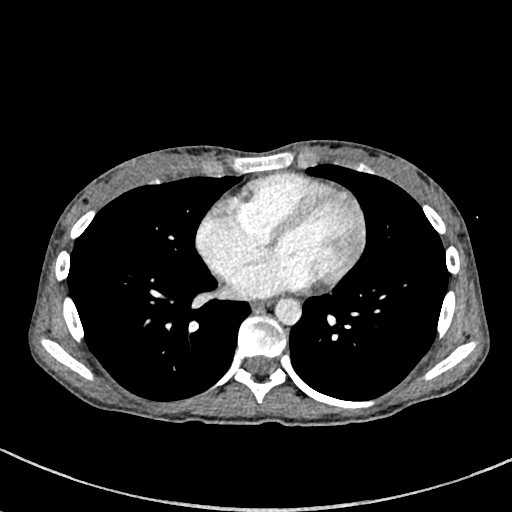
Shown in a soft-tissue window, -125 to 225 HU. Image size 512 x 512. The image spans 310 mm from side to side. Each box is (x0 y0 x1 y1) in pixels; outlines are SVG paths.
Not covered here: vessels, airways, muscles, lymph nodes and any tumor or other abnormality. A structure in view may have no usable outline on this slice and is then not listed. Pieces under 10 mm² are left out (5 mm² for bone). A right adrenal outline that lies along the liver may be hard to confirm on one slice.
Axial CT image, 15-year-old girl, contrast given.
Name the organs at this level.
Right breast, right lung, heart, vertebral canal, esophagus, left lung and left breast.
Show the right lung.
Outline M225 176H231L237 182L207 208L193 238V248L216 285L212 289L198 291L188 303L152 287L147 292L152 298L170 304L188 305L191 312L211 300L246 303L249 312L237 328L233 356L223 374L198 393L163 400L137 395L110 374L86 342L84 326L68 284L74 245L107 204L135 188L159 186L187 178Z with a hole M190 319L200 324V328L190 335L191 353L187 342Z with a hole M167 321L173 322L169 333L163 326Z; area 97.0 cm².
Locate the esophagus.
At (250 299 265 312).
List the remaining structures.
Right breast: outline M162 153L185 154L196 159L198 164L194 169L182 173L152 175L144 182L121 191L85 210L69 226L60 227L61 221L73 201L100 176L133 158Z; area 11.7 cm²
Heart: outline M272 170H293L346 189L361 211L363 247L345 273L325 290L235 298L223 290L198 251L196 235L218 199L251 174Z; area 62.1 cm²
Vertebral canal: (249 358 272 378)
Left lung: outline M322 164L377 176L398 186L417 203L437 233L445 253L447 285L429 348L397 384L370 399H341L311 387L296 372L290 355V332L302 317L304 303L325 294L330 296L361 259L366 247V218L358 198L341 183L308 171Z with a hole M328 313L336 317V326L330 328L327 325L325 316Z; area 80.1 cm²
Left breast: outline M374 157L391 158L409 168L441 197L453 214L456 225H450L431 205L398 180L374 167L370 163V159Z; area 5.6 cm²
Bone: outline M43 340H49L56 343L72 358L83 365L91 374V378L89 379L84 377L56 359L45 348L42 343Z; (55 251 69 280); outline M66 298L70 299L73 303L81 324L83 334L79 340L74 338L65 322L63 315V304Z; outline M90 211L93 212L91 220L82 232L73 238L70 235L71 229L81 217Z; (153 179 159 183); outline M253 317L273 320L285 336V344L277 355L272 357L263 354L245 355L240 359L237 367L249 373L250 379L253 382L260 384L270 382V376L278 369L284 373V380L271 387L264 394L260 403L254 393L244 383L235 378V373L222 384H217L231 368L234 357L239 349L238 337L240 327L244 321Z; (235 154 291 171); outline M285 355L288 357L290 365L296 375L313 390L338 400L349 402L372 403L364 407L346 408L318 401L308 395L294 382L282 365L281 359Z; (358 164 372 173); outline M424 206H428L431 208L440 217L445 226V231L443 233H440L432 225L424 212Z; outline M471 342L474 344V346L465 357L450 368L434 377L430 379L426 378V374L430 370L447 358L458 347Z; (438 292 455 336); (446 247 459 273)
Body surface (skin): outline M307 140L350 141L395 154L423 171L458 209L469 234L489 333V346L483 362L462 385L441 397L372 421L313 427L274 423L217 425L161 421L101 409L71 393L36 362L30 351L28 331L44 255L61 214L91 181L126 160L165 148L200 145L261 152Z